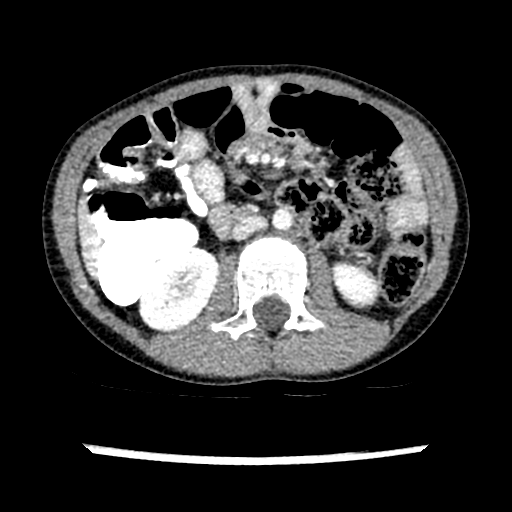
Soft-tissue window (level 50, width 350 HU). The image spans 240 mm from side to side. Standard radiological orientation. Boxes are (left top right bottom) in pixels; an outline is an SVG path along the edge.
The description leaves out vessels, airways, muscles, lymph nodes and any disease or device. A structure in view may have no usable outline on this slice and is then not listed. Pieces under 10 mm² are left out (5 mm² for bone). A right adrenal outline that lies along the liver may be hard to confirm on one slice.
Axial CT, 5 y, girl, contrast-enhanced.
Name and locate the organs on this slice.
- Liver: outline M81 195L85 197L93 229L99 243L95 279L91 277L86 267L78 230L76 207L77 200Z
- Small intestine: outline M264 81L279 83L267 103L269 121L279 128L298 131L308 142L325 152L330 165L323 177L288 173L277 179L263 178L258 170L282 168L287 159L268 151L253 154L243 146L234 153L233 160L266 189L267 197L263 201L250 199L233 190L223 201L213 204L204 217H199L189 208L174 174L163 167L152 172L145 189L114 186L80 192L91 159L111 132L128 118L179 96L239 82H251L249 95L257 99L261 93L260 82Z; (384 190 429 231)
- Large intestine: outline M116 188L137 190L157 206H181L185 217L199 232L197 244L176 249L152 266L138 298L127 306L113 303L98 283L101 243L86 198L93 192Z; (250 84 260 98); outline M281 82H296L363 100L378 107L398 126L404 140L392 153L406 192L378 210L375 217L377 238L370 248L362 251L341 246L321 249L309 241L296 216L274 201L276 189L294 176L313 178L332 187L346 170L341 159L309 141L297 129L283 128L270 120L268 105Z; outline M404 228H421L425 231L427 235L425 246L427 262L422 281L413 295L402 306L393 307L384 300L380 292L377 272L388 238L395 230Z
- Right kidney: outline M185 248L206 250L216 259L218 274L213 291L202 311L186 326L168 331L152 329L143 322L139 313L143 290L156 264L173 252Z
- Duodenum: (207 202 246 240)
- Spinal canal: (253 295 290 329)
- Left kidney: (331 261 378 309)
- Spleen: (394 143 422 190)
- Skeleton: outline M270 237L288 241L303 254L307 283L302 301L306 310L323 326L313 330L286 329L284 325L291 314L290 305L273 292L262 295L253 304L252 315L256 323L253 328L242 332L236 339L227 331H214L212 323L223 322L238 312L239 296L235 278L242 252L253 242Z
- Outer skin contour: outline M242 64L316 66L374 86L423 115L447 144L461 173L468 203L469 235L458 280L441 311L414 342L362 373L317 383L261 381L231 386H206L172 379L126 359L98 340L72 312L50 273L42 235L44 193L52 166L71 135L100 112L160 81L193 70Z